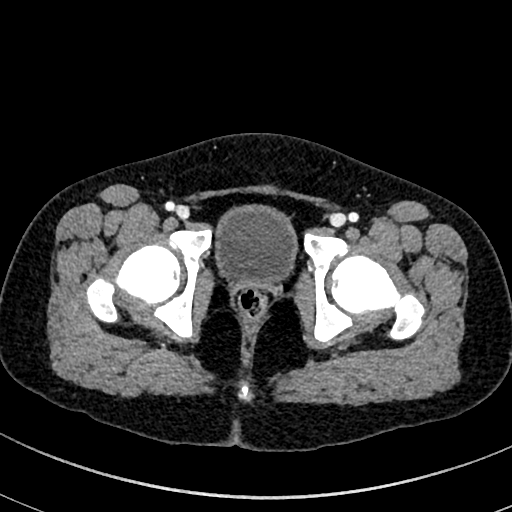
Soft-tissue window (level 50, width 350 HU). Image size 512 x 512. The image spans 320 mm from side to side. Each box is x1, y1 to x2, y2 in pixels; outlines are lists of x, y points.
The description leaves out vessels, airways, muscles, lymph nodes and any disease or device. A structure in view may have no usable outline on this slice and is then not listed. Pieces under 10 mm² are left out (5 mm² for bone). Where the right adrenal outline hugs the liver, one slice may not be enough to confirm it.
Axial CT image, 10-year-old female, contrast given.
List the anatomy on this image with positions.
- Right proximal femur: x1=86 y1=278 x2=117 y2=322; outline [148, 245, 158, 245, 166, 248, 174, 255, 179, 264, 180, 273, 177, 289, 168, 298, 158, 302, 144, 301, 123, 290, 115, 282, 125, 260, 138, 249]
- Urinary bladder: outline [252, 204, 274, 208, 293, 227, 297, 252, 290, 273, 283, 279, 268, 282, 237, 281, 228, 279, 218, 270, 215, 254, 218, 221, 228, 210]
- Rectum: x1=237 y1=287 x2=267 y2=341
- Left proximal femur: outline [350, 256, 364, 256, 373, 260, 384, 268, 401, 297, 410, 294, 419, 301, 424, 314, 420, 326, 412, 335, 400, 340, 390, 337, 390, 331, 397, 318, 394, 307, 352, 313, 335, 301, 331, 293, 331, 277, 338, 264]
- Other bones: outline [205, 229, 210, 230, 211, 239, 207, 249, 197, 259, 198, 268, 191, 304, 192, 331, 191, 335, 184, 337, 178, 335, 154, 313, 158, 307, 181, 295, 187, 284, 187, 268, 184, 255, 177, 246, 174, 248, 170, 245, 170, 236, 174, 232, 181, 230, 201, 231]; outline [308, 233, 322, 237, 339, 238, 345, 243, 347, 250, 341, 256, 336, 254, 330, 261, 324, 277, 323, 288, 328, 303, 348, 316, 351, 319, 351, 325, 326, 341, 320, 341, 314, 335, 316, 323, 316, 286, 314, 273, 316, 266, 304, 247, 304, 238]
- Outer skin contour: outline [247, 132, 283, 134, 327, 146, 442, 196, 478, 224, 497, 255, 510, 284, 511, 295, 510, 373, 488, 397, 450, 419, 399, 429, 356, 443, 304, 453, 250, 451, 235, 447, 167, 445, 144, 439, 48, 401, 22, 386, 1, 367, 1, 280, 25, 230, 52, 197, 98, 172, 211, 138]